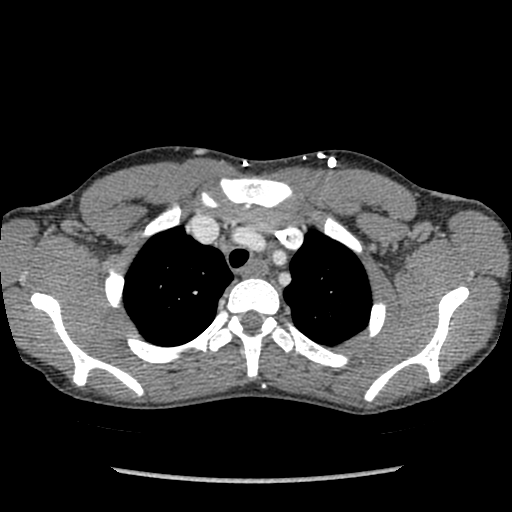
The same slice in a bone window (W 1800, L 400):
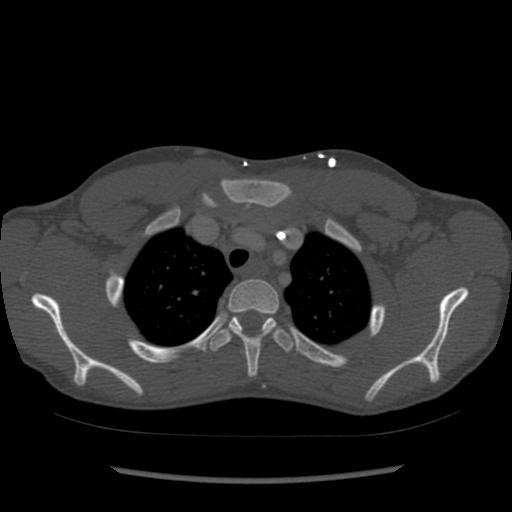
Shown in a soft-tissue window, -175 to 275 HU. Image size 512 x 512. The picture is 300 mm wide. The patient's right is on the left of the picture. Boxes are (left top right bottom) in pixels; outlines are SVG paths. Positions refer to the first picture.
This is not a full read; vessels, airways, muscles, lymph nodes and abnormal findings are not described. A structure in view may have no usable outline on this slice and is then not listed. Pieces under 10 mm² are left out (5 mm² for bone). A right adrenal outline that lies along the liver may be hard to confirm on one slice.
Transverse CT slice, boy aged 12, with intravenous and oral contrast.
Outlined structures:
- Vertebral canal: (241 310 262 329)
- Right lung: outline M172 228H181L197 243L218 250L232 277L217 299L211 322L201 332L178 345H160L149 341L128 313L124 286L132 264L146 243Z; area 30.7 cm²
- Left lung: outline M310 232H318L348 249L363 268L369 287L367 323L337 343H320L302 332L294 323L292 309L284 298V291L292 281L290 263Z; area 24.4 cm²
- Esophagus: (242 258 268 277); area 1.4 cm²
- Bone: outline M35 293L45 294L57 301L60 308L61 320L66 333L84 353L129 375L139 384L142 392L138 394L111 372L101 367H93L90 369L83 384L79 385L76 383L74 380L75 365L72 355L57 333L48 314L35 307L32 303L31 297Z; (106 272 123 305); outline M131 339H136L153 346L162 348H174L177 351L174 358L169 361L152 363L141 358L132 350L129 344V341Z; outline M176 207L180 211L179 220L176 224L150 234L145 233L146 227L151 222L164 213Z; outline M249 279L263 280L277 293L278 306L271 316L278 328L287 333L294 328L315 344L341 355L345 359L344 363L333 367L310 359L294 347L286 350L269 332L261 337L257 372L250 376L242 339L234 333L226 343L215 350L209 347L199 349L188 346L187 344L200 335L222 312L227 314L228 319L236 316L246 336L252 338L262 332V325L268 317L266 314L253 309L233 313L228 309L232 290Z; (202 194 211 203); (221 179 290 207); outline M328 219L334 221L355 238L361 247L360 249L355 250L327 234L324 230V225Z; outline M459 287L466 288L468 294L450 316L447 334L437 357L439 378L436 381H432L428 370L424 365L420 363H410L396 371L372 399H366L365 395L367 391L380 376L417 355L430 342L438 325V305L441 299L447 293Z; (370 305 385 335)
- Body surface (skin): outline M162 146L208 148L260 160L322 150H348L379 160L425 188L484 204L510 227L511 240L510 298L490 352L442 394L400 409L366 415L262 397L231 398L165 409H131L84 401L60 391L24 360L16 345L1 299V218L17 208L49 202L69 193L97 170L122 156Z